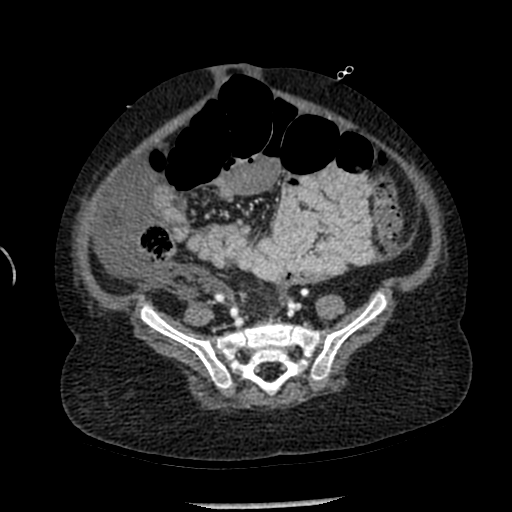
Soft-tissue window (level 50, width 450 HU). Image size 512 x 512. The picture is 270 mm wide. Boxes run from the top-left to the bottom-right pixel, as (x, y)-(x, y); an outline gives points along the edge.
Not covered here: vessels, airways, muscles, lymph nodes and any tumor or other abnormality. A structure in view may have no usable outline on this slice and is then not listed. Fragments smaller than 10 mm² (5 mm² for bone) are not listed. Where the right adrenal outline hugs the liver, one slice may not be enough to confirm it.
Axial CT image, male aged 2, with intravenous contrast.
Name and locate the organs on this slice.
| Structure | Location |
|---|---|
| Large bowel | (137, 222)-(175, 263); outline (212, 97) (220, 103) (226, 114) (231, 155) (214, 180) (188, 193) (187, 208) (181, 210) (175, 206) (174, 187) (148, 165) (147, 155) (155, 147) (162, 150) (172, 146) (178, 132) (189, 125) (190, 118); (280, 270)-(297, 287); (371, 172)-(405, 253); (377, 149)-(387, 164) |
| Small bowel | outline (236, 72) (261, 79) (275, 94) (296, 104) (299, 113) (320, 113) (336, 121) (341, 130) (358, 131) (372, 141) (375, 161) (368, 181) (370, 193) (367, 201) (374, 222) (371, 237) (383, 259) (363, 266) (349, 262) (348, 271) (315, 283) (298, 283) (297, 272) (284, 269) (276, 283) (242, 270) (235, 262) (220, 268) (186, 249) (184, 241) (176, 242) (170, 229) (155, 212) (152, 188) (156, 184) (172, 188) (172, 205) (184, 213) (191, 227) (234, 222) (252, 246) (269, 234) (270, 224) (277, 215) (283, 174) (263, 193) (235, 194) (227, 199) (223, 199) (219, 188) (212, 184) (233, 155) (228, 114) (215, 90) (224, 78) |
| Bone | outline (145, 306) (150, 308) (175, 330) (196, 340) (208, 341) (215, 357) (224, 366) (229, 375) (231, 382) (230, 384) (227, 387) (216, 385) (200, 357) (191, 348) (148, 324) (141, 316) (141, 311); outline (268, 324) (287, 325) (291, 326) (293, 329) (295, 327) (300, 327) (314, 333) (316, 332) (318, 334) (318, 339) (308, 356) (305, 354) (305, 349) (298, 343) (287, 345) (267, 344) (259, 347) (250, 347) (248, 345) (248, 339) (246, 338) (245, 344) (235, 351) (232, 359) (228, 358) (217, 347) (219, 338) (239, 332) (242, 333) (247, 329); outline (270, 349) (279, 350) (286, 356) (286, 358) (290, 362) (293, 363) (299, 360) (305, 360) (307, 362) (307, 366) (301, 373) (289, 376) (273, 392) (271, 390) (268, 391) (264, 389) (255, 381) (244, 377) (242, 375) (243, 372) (241, 369) (238, 367) (233, 368) (231, 365) (234, 361) (242, 366) (247, 365) (258, 351) with a hole (266, 359) (278, 359) (282, 361) (288, 368) (283, 375) (271, 383) (263, 381) (253, 373) (254, 366) (260, 361); outline (379, 293) (384, 297) (385, 306) (374, 317) (354, 330) (343, 340) (336, 350) (329, 365) (329, 370) (325, 374) (324, 378) (321, 379) (312, 374) (313, 364) (322, 352) (327, 336) (333, 332) (341, 330) (359, 317) |
| Body surface (skin) | outline (222, 65) (297, 68) (338, 78) (396, 121) (439, 172) (454, 200) (465, 237) (468, 283) (463, 328) (472, 362) (467, 392) (460, 404) (444, 418) (414, 431) (352, 449) (253, 461) (205, 462) (116, 447) (90, 437) (68, 417) (62, 403) (60, 380) (71, 338) (58, 304) (54, 278) (56, 237) (68, 195) (97, 142) (134, 101) (174, 76) |